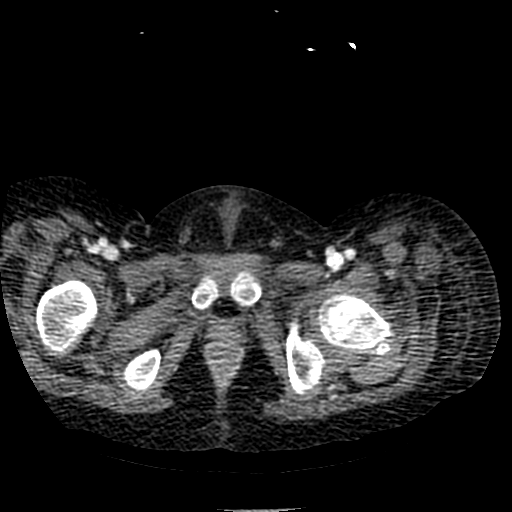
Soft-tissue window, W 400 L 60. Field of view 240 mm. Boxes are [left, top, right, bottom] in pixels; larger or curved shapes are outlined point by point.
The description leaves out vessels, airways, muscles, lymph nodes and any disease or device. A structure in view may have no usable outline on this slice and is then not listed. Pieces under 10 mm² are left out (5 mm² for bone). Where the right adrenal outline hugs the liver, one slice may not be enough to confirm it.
CT, axial slice, 4 y, male, contrast-enhanced.
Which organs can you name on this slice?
Rectum, right proximal femur and left proximal femur.
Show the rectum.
Outline 213,340 228,340 236,342 243,350 243,355 237,370 233,376 225,382 218,382 213,378 206,362 205,348; 2.8 cm².
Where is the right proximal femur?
Outline 70,281 78,281 90,290 97,309 93,319 80,336 66,349 57,352 49,349 42,341 36,324 36,313 39,301 47,291; 6.9 cm².
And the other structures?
- Left proximal femur: outline 336,295 352,295 363,300 389,325 391,332 386,338 389,346 386,352 376,353 373,350 339,347 326,339 320,327 319,311 324,300; 7.0 cm²
- Other bones: outline 151,350 156,350 159,353 160,358 157,372 153,381 147,387 144,389 137,389 128,384 124,376 124,373 128,365 135,358; outline 206,279 211,280 215,284 217,295 207,306 200,308 193,303 192,296 196,289; outline 241,273 249,275 259,287 260,293 258,298 250,304 245,304 237,300 231,292 233,282; outline 293,325 296,327 296,332 299,338 304,342 308,340 310,341 323,361 317,382 301,393 298,393 293,388 288,375 286,341
- Skin surface: outline 46,175 76,178 112,200 143,213 155,212 195,190 218,185 260,190 318,219 330,218 358,202 383,194 410,192 429,196 455,211 472,229 487,254 500,305 499,330 493,349 481,374 466,389 408,423 348,441 257,453 160,451 119,443 76,429 58,417 36,386 1,303 1,210 17,184